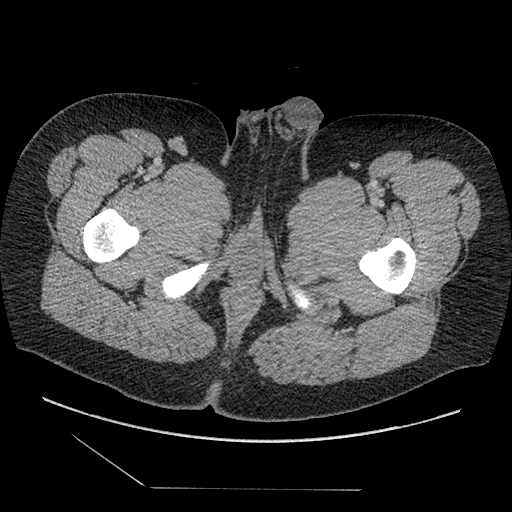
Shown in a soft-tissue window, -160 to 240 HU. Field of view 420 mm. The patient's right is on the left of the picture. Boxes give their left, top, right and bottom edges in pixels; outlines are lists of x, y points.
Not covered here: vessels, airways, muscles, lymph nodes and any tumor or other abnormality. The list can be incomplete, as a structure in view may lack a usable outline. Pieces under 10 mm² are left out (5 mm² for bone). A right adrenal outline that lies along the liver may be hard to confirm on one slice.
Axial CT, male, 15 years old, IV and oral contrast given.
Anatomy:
- Gonad (testis): outline (297, 98) (307, 99) (318, 108) (320, 116) (316, 122) (309, 126) (298, 128) (295, 127) (286, 118) (282, 107) (285, 104)
- Right proximal femur: outline (107, 209) (115, 211) (130, 226) (136, 226) (139, 230) (139, 236) (134, 245) (115, 258) (100, 262) (92, 260) (87, 256) (83, 243) (83, 231) (86, 223) (92, 217)
- Left proximal femur: outline (395, 238) (407, 244) (415, 254) (413, 275) (405, 289) (396, 294) (378, 286) (358, 267) (360, 258) (364, 254) (382, 248)
- Other bones: outline (205, 263) (207, 264) (205, 270) (190, 289) (177, 297) (167, 296) (163, 290) (163, 281) (167, 277); left=296, top=294, right=308, bottom=307
- Outer skin contour: outline (116, 92) (153, 94) (194, 102) (212, 112) (229, 131) (245, 111) (271, 108) (291, 98) (302, 97) (315, 103) (329, 122) (361, 114) (415, 114) (445, 120) (474, 135) (491, 157) (510, 221) (510, 290) (499, 332) (487, 360) (349, 413) (302, 421) (263, 423) (231, 419) (208, 409) (167, 409) (142, 403) (21, 348) (8, 318) (0, 272) (1, 221) (18, 162) (30, 139) (53, 115) (85, 98)